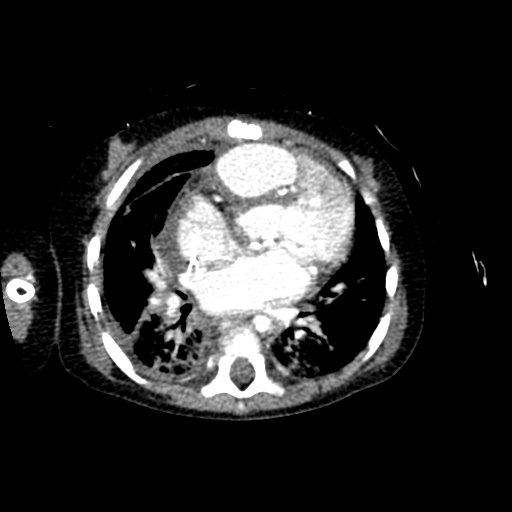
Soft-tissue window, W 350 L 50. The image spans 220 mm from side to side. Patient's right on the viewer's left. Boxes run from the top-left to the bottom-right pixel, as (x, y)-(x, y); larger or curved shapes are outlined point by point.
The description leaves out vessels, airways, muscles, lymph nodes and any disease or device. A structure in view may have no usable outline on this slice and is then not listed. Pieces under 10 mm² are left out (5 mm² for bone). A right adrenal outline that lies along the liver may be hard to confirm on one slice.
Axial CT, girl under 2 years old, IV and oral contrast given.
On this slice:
Spinal canal: (229, 359)-(253, 382)
Right lung: outline (190, 149) (208, 150) (213, 155) (212, 160) (173, 206) (154, 247) (154, 264) (147, 273) (152, 286) (150, 303) (163, 325) (175, 336) (194, 336) (198, 340) (196, 356) (188, 368) (182, 373) (171, 374) (140, 363) (110, 319) (101, 299) (100, 252) (108, 225) (133, 183) (163, 158)
Left lung: outline (359, 202) (369, 209) (373, 217) (383, 251) (386, 266) (383, 306) (375, 327) (357, 354) (341, 367) (324, 371) (312, 360) (310, 341) (321, 332) (317, 311) (323, 298) (322, 291) (352, 248)
Heart: outline (251, 141) (281, 142) (306, 150) (338, 173) (353, 202) (351, 242) (332, 272) (303, 299) (259, 310) (205, 312) (175, 275) (184, 266) (175, 239) (177, 215) (188, 194) (218, 156) (232, 146)
Esophagus: (208, 312)-(252, 328)
Right nipple region: outline (117, 135) (121, 138) (121, 141) (123, 143) (137, 139) (137, 144) (120, 166) (108, 178) (101, 181) (97, 178) (96, 174) (105, 165) (108, 152) (108, 141) (112, 137)
Left nipple region: outline (351, 152) (370, 156) (374, 159) (373, 166) (377, 180) (380, 185) (380, 189) (378, 191) (375, 192) (372, 190) (366, 178) (354, 162) (351, 156)
Bones: (6, 279)-(34, 302); (87, 236)-(99, 268); (87, 284)-(101, 315); outline (103, 333) (107, 333) (116, 343) (130, 362) (134, 373) (144, 380) (144, 383) (140, 383) (130, 377) (113, 360) (108, 353) (102, 340); outline (138, 160) (139, 163) (126, 185) (113, 203) (110, 206) (108, 206) (108, 196) (115, 184) (128, 168); outline (243, 332) (256, 339) (258, 353) (263, 358) (265, 376) (279, 387) (282, 392) (270, 393) (259, 391) (248, 397) (237, 397) (227, 392) (205, 396) (202, 393) (202, 389) (210, 384) (218, 374) (218, 363) (220, 358) (226, 354) (225, 348) (227, 344) (225, 342) (231, 341) (237, 333) with a hole (238, 355) (245, 356) (249, 359) (254, 366) (256, 375) (251, 384) (242, 392) (233, 384) (228, 374) (230, 364); (230, 122)-(260, 137); (339, 160)-(353, 176); (365, 314)-(389, 358); (377, 220)-(388, 250); (386, 267)-(397, 295)
Skin surface: outline (195, 105) (240, 111) (295, 109) (320, 114) (363, 136) (391, 164) (405, 190) (419, 231) (426, 267) (426, 288) (423, 324) (417, 343) (404, 364) (389, 378) (311, 411) (268, 419) (230, 421) (187, 417) (144, 407) (100, 392) (56, 364) (36, 366) (22, 356) (1, 305) (1, 231) (34, 228) (44, 223) (76, 168) (97, 144) (115, 131) (162, 110)